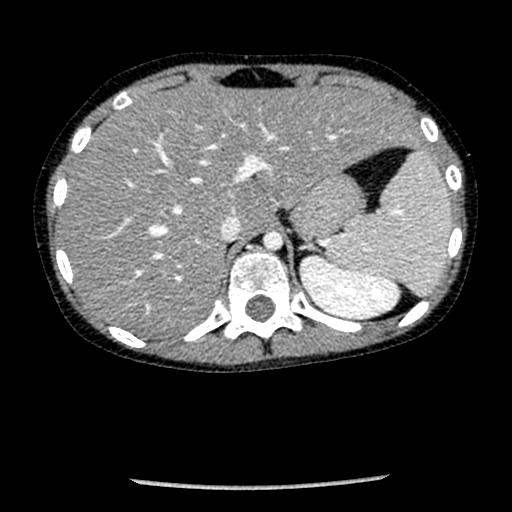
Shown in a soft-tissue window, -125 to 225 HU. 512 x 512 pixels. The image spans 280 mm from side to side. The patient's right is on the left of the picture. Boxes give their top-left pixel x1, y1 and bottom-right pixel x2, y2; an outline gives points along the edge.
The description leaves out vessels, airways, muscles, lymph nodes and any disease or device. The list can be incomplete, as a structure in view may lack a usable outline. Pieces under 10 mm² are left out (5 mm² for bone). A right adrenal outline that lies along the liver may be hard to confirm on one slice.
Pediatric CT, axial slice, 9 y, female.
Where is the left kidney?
Outline [312, 255, 319, 256, 340, 268, 388, 278, 399, 288, 396, 303, 382, 313, 361, 319, 341, 317, 322, 309, 308, 295, 299, 273, 300, 262].
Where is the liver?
Outline [206, 84, 256, 88, 342, 86, 362, 90, 406, 112, 423, 132, 439, 160, 425, 149, 391, 146, 318, 179, 293, 205, 279, 207, 266, 222, 253, 229, 246, 231, 235, 215, 226, 217, 219, 227, 220, 240, 225, 248, 223, 268, 210, 309, 200, 320, 178, 333, 162, 338, 146, 337, 103, 319, 90, 307, 76, 283, 63, 237, 70, 178, 84, 146, 110, 117, 150, 94].
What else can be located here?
- Spinal canal: outline [258, 295, 266, 296, 269, 298, 273, 303, 274, 307, 272, 314, 267, 319, 260, 321, 252, 319, 246, 313, 246, 305, 248, 301, 254, 296]
- Stomach: outline [333, 174, 347, 175, 358, 184, 366, 199, 365, 209, 324, 235, 308, 235, 298, 231, 291, 221, 293, 209, 312, 186]
- Left adrenal gland: x1=298 y1=234 x2=321 y2=251
- Spleen: outline [415, 151, 426, 152, 435, 162, 447, 190, 451, 212, 443, 270, 434, 289, 425, 296, 419, 296, 387, 275, 338, 265, 325, 253, 329, 237, 341, 233, 346, 223, 359, 216, 380, 212, 384, 188, 408, 155]
- Bones: x1=53 y1=179 x2=67 y2=205; outline [59, 250, 63, 251, 67, 257, 72, 274, 71, 282, 68, 282, 64, 278, 58, 267, 56, 253]; x1=72 y1=128 x2=90 y2=152; outline [111, 327, 115, 327, 130, 333, 142, 341, 144, 345, 141, 347, 134, 347, 120, 341, 114, 337, 110, 332, 109, 329]; x1=114 y1=92 x2=131 y2=108; outline [255, 253, 271, 254, 279, 262, 289, 289, 287, 301, 290, 304, 294, 296, 301, 292, 315, 310, 356, 323, 360, 328, 350, 332, 341, 331, 293, 311, 300, 321, 301, 328, 298, 330, 280, 326, 267, 337, 243, 331, 231, 338, 225, 334, 231, 322, 228, 319, 197, 339, 186, 340, 184, 338, 210, 316, 217, 300, 230, 311, 231, 272, 240, 258] with a hole [257, 293, 269, 296, 275, 304, 273, 315, 265, 322, 254, 321, 244, 311, 247, 300]; x1=399 y1=301 x2=428 y2=326; x1=421 y1=118 x2=437 y2=141; x1=445 y1=165 x2=461 y2=189; x1=448 y1=228 x2=461 y2=256
- Skin surface: outline [186, 52, 343, 54, 367, 58, 400, 74, 444, 114, 471, 160, 477, 184, 478, 214, 465, 281, 450, 310, 433, 328, 406, 343, 345, 359, 263, 371, 206, 373, 159, 367, 114, 355, 88, 342, 71, 327, 46, 279, 34, 234, 34, 191, 42, 164, 69, 118, 105, 81, 138, 64]